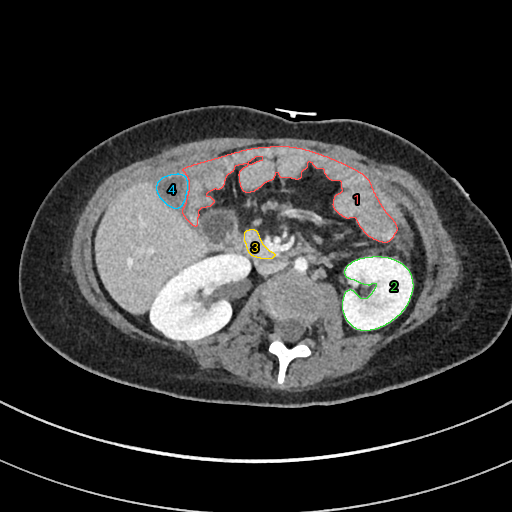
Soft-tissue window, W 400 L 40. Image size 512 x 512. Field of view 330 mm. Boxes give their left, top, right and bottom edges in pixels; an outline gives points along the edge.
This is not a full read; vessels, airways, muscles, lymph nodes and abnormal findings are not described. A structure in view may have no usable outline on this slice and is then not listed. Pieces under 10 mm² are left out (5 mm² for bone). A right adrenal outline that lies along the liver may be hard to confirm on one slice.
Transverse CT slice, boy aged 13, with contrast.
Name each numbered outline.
1: small intestine
2: left kidney
3: pancreas
4: gallbladder
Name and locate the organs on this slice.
- Liver: outline (150, 179) (158, 198) (200, 236) (208, 251) (173, 274) (158, 289) (144, 311) (134, 313) (123, 307) (106, 288) (96, 262) (95, 242) (102, 218) (111, 203) (131, 186); 37.5 cm²
- Right kidney: outline (224, 254) (238, 254) (247, 258) (250, 262) (247, 274) (235, 281) (200, 287) (191, 299) (207, 310) (219, 300) (227, 301) (231, 307) (229, 320) (216, 331) (200, 338) (183, 340) (167, 337) (150, 319) (150, 308) (160, 290) (188, 267) (201, 260); 20.8 cm²
- Gallbladder: left=156, top=173, right=187, bottom=208; 3.6 cm²
- Small intestine: outline (270, 146) (309, 150) (362, 173) (396, 224) (393, 237) (387, 242) (373, 239) (354, 217) (346, 218) (339, 214) (332, 204) (334, 196) (342, 190) (341, 182) (329, 179) (322, 168) (316, 168) (309, 161) (300, 178) (280, 177) (276, 172) (273, 179) (250, 192) (242, 190) (238, 175) (247, 164) (236, 165) (221, 188) (206, 194) (214, 202) (198, 211) (197, 225) (192, 225) (185, 218) (182, 209) (189, 180) (183, 168) (241, 150); 31.7 cm²
- Duodenum: left=198, top=209, right=245, bottom=252; 6.4 cm²
- Pancreas: outline (249, 229) (254, 229) (257, 231) (262, 243) (275, 254) (272, 258) (260, 258) (253, 256) (248, 252) (244, 241) (244, 232); 2.3 cm²
- Left kidney: outline (372, 256) (388, 257) (402, 263) (411, 274) (413, 288) (407, 305) (394, 319) (375, 329) (360, 330) (353, 327) (344, 316) (342, 310) (344, 293) (351, 289) (361, 298) (366, 298) (376, 284) (368, 285) (350, 279) (345, 276) (344, 270) (352, 261); 16.4 cm²
- Bones: outline (274, 341) (281, 342) (288, 350) (291, 350) (298, 345) (304, 345) (310, 351) (309, 355) (304, 357) (294, 357) (288, 362) (285, 368) (283, 381) (281, 383) (278, 382) (280, 361) (278, 357) (269, 350) (270, 345)
- Skin surface: outline (217, 105) (247, 107) (295, 123) (338, 118) (358, 120) (392, 132) (420, 148) (461, 185) (510, 249) (510, 323) (482, 353) (439, 375) (338, 405) (264, 407) (181, 399) (117, 383) (63, 357) (31, 326) (18, 287) (22, 249) (40, 204) (58, 179) (81, 156) (114, 134) (165, 114)